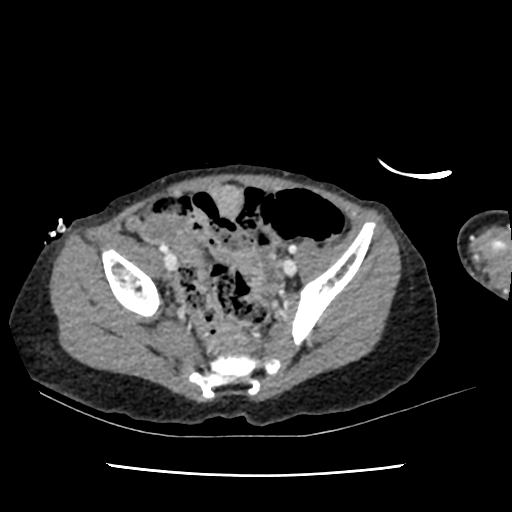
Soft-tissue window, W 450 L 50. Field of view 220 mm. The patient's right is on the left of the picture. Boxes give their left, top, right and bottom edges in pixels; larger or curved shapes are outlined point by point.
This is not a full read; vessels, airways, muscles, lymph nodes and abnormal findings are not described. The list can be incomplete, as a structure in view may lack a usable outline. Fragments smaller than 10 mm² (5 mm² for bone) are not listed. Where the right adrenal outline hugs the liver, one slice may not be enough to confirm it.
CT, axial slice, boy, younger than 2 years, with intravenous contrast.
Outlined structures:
Small intestine: outline (225, 184) (234, 184) (242, 189) (243, 202) (233, 217) (237, 228) (250, 237) (262, 230) (287, 243) (287, 258) (281, 262) (286, 286) (276, 292) (269, 304) (252, 295) (253, 286) (237, 266) (218, 260) (209, 263) (206, 266) (208, 286) (200, 278) (194, 261) (179, 261) (163, 243) (145, 240) (138, 232) (129, 231) (125, 226) (129, 216) (157, 198) (179, 197); 17.3 cm²
Large intestine: outline (182, 261) (190, 261) (195, 265) (199, 280) (207, 288) (210, 286) (210, 264) (219, 262) (237, 268) (252, 288) (251, 296) (269, 308) (270, 320) (253, 330) (243, 327) (223, 328) (217, 334) (216, 345) (206, 344) (198, 335) (185, 304) (174, 294) (172, 283); outline (245, 186) (254, 186) (269, 192) (297, 187) (311, 190) (327, 198) (343, 213) (346, 219) (345, 229) (339, 236) (326, 242) (286, 241) (261, 228) (249, 234) (235, 223) (235, 218) (245, 203); 18.0 cm²
Rectum: left=218, top=328, right=257, bottom=354; 1.5 cm²
Bones: outline (110, 249) (114, 250) (121, 258) (138, 269) (153, 284) (159, 304) (150, 316) (141, 315) (126, 308) (114, 295) (106, 277) (102, 260) (102, 254); outline (229, 356) (244, 356) (250, 360) (253, 360) (255, 362) (255, 366) (246, 375) (235, 376) (225, 383) (212, 386) (210, 389) (213, 392) (213, 396) (205, 397) (203, 395) (201, 387) (195, 382) (190, 381) (190, 375) (194, 372) (202, 377) (215, 374) (216, 372) (212, 369) (212, 363) (220, 357) (226, 358); left=248, top=380, right=259, bottom=394; left=266, top=360, right=280, bottom=373; outline (367, 222) (373, 222) (375, 225) (357, 271) (327, 305) (309, 333) (296, 344) (292, 335) (292, 322) (298, 304) (302, 299) (302, 292) (309, 284) (335, 265); left=494, top=242, right=503, bottom=247
Skin surface: outline (214, 166) (261, 166) (279, 170) (370, 200) (393, 215) (425, 265) (435, 296) (439, 326) (431, 356) (410, 379) (374, 403) (341, 413) (299, 417) (273, 425) (252, 425) (234, 419) (217, 419) (197, 425) (162, 425) (97, 411) (55, 393) (34, 377) (14, 336) (12, 310) (30, 269) (49, 239) (72, 221) (165, 176); outline (486, 212) (497, 212) (510, 217) (508, 221) (511, 229) (510, 291) (496, 291) (481, 284) (468, 272) (460, 257) (458, 240) (463, 228) (475, 216)